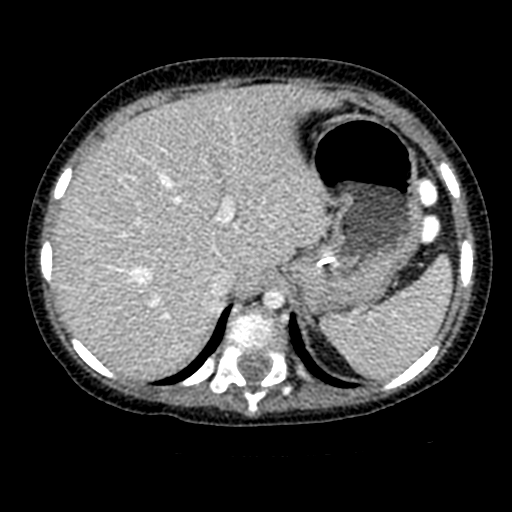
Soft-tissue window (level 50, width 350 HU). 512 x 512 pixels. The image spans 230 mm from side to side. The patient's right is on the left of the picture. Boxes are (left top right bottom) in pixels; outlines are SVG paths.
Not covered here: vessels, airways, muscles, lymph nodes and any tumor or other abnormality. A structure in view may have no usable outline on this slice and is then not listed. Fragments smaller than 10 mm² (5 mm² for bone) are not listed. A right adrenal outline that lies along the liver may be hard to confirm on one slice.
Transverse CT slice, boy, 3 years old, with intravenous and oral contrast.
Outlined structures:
Liver: outline M264 84L302 86L336 100L293 117L288 123L303 162L327 208L328 219L323 234L310 246L267 271L245 291L226 299L217 310L203 345L175 371L162 377L144 379L112 368L73 336L63 323L54 300V229L72 178L105 137L146 110L213 92Z
Right lung: outline M220 322H222L223 325L222 330L220 337L214 348L203 358L199 365L190 373L177 378L176 377L178 375L188 368L202 354L212 339Z
Spinal canal: (239 353 268 381)
Stomach: outline M358 117L377 120L392 128L415 156V192L422 212L420 243L416 253L390 278L373 303L315 313L303 303L301 290L288 280L282 269L320 242L329 228L330 208L311 168L312 146L328 127Z
Left adrenal gland: (302 306 318 332)
Spleen: outline M441 255L446 256L450 263L451 290L444 316L430 344L412 363L393 375L368 378L359 374L328 340L319 319L325 314L367 309L385 301L415 282Z
Large intestine: (417 178 436 205); (422 214 438 243)
Bones: (41 242 51 280); (54 168 71 198); outline M73 340H76L85 347L112 375H104L90 366L74 348Z; (183 359 213 385); outline M231 346H233L241 352L236 358V367L244 379L245 383L240 386L234 382H230L223 391L216 392L212 389L211 383L218 372L220 360L224 355V352L228 347Z; (228 315 269 346); (245 392 264 410); (261 353 285 386); (284 387 290 393); outline M434 346L437 347L434 357L421 371L412 378L399 385L389 388L386 387L389 383L402 374L413 363Z; (440 163 459 197); (460 241 472 285)
Skin surface: outline M228 56L325 58L369 68L391 78L418 97L460 148L477 180L487 211L492 248L491 284L485 311L471 345L456 367L434 385L387 408L348 419L299 425L212 426L134 413L107 404L81 388L47 347L28 298L24 248L34 194L56 149L81 116L125 80L173 62Z